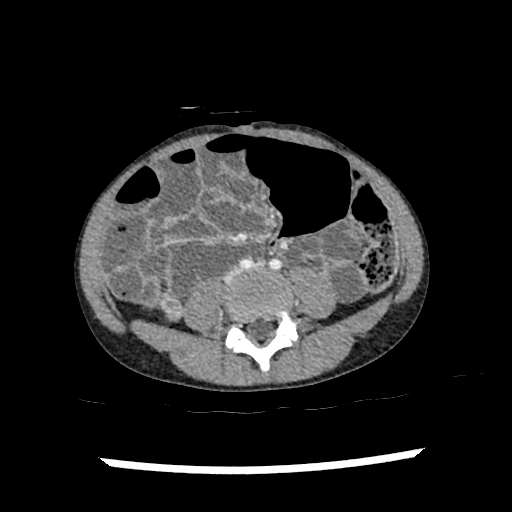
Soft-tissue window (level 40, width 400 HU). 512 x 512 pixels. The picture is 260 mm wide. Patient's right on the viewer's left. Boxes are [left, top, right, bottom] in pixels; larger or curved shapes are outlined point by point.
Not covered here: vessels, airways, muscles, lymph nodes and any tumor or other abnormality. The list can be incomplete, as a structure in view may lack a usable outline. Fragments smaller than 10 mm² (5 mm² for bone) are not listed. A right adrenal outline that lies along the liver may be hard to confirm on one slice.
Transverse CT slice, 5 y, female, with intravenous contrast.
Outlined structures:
- Small intestine: outline 226,133 253,135 243,150 243,163 249,174 265,185 269,222 265,255 260,259 243,257 234,267 200,279 185,299 182,316 175,321 165,319 158,307 117,298 106,284 102,268 103,230 117,189 144,165; outline 347,218 366,244 356,269 366,294 350,304 341,302 328,281 318,273 286,265 281,259 296,238 310,236; 65.2 cm²
- Large intestine: outline 257,137 276,138 341,153 349,162 352,196 362,180 372,183 389,209 396,235 398,270 387,287 374,294 360,276 359,266 368,245 352,219 349,206 343,219 312,233 284,238 274,252 268,250 279,219 268,201 266,184 250,173 244,160 247,147; 29.6 cm²
- Bones: outline 282,312 285,312 289,319 295,324 297,338 291,341 291,345 281,347 269,357 268,369 263,370 260,364 249,354 245,352 236,352 226,345 226,338 228,333 233,327 235,327 240,330 244,336 257,348 266,347 276,336 276,330 283,318 281,313
- Skin surface: outline 262,121 294,124 320,132 377,168 403,194 423,230 429,261 427,289 415,321 391,349 375,360 343,375 302,387 248,392 212,391 160,381 126,367 113,358 92,333 76,291 76,245 90,208 102,192 146,152 168,138 202,125 236,128